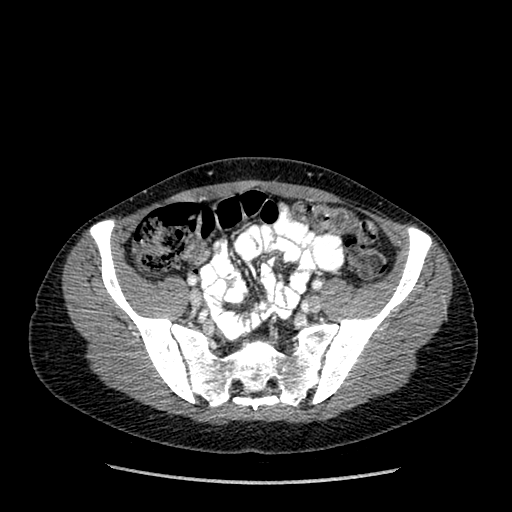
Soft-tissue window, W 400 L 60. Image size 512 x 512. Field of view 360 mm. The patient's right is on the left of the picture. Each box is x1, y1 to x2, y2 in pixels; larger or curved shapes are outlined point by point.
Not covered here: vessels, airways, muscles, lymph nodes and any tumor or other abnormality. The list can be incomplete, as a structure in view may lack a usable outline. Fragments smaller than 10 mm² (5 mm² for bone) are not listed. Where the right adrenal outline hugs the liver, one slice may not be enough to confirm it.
CT, axial slice, 16 y, girl, IV and oral contrast given.
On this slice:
Large bowel: outline [180, 201, 200, 201, 212, 206, 216, 229, 211, 236, 209, 258, 191, 272, 175, 271, 162, 277, 147, 277, 135, 268, 130, 258, 134, 230, 155, 208]; outline [298, 201, 338, 206, 353, 212, 360, 219, 370, 220, 377, 228, 377, 245, 387, 261, 385, 272, 371, 280, 357, 277, 356, 271, 348, 261, 344, 243, 338, 235, 316, 231, 294, 215, 291, 206]; area 43.6 cm²
Small bowel: outline [250, 189, 277, 196, 286, 204, 293, 218, 312, 232, 337, 236, 344, 260, 337, 269, 316, 269, 312, 273, 286, 319, 274, 311, 246, 334, 228, 339, 210, 314, 200, 271, 213, 255, 214, 239, 219, 230, 215, 202]; area 65.7 cm²
Bone: outline [106, 220, 113, 222, 110, 248, 115, 274, 132, 309, 140, 316, 167, 318, 173, 324, 200, 332, 214, 344, 209, 350, 222, 361, 243, 349, 246, 343, 253, 342, 265, 342, 284, 356, 291, 357, 299, 343, 297, 336, 304, 328, 322, 323, 338, 324, 343, 319, 364, 319, 379, 313, 392, 297, 404, 271, 409, 249, 408, 230, 420, 230, 431, 243, 413, 289, 373, 331, 358, 360, 333, 393, 315, 404, 312, 402, 317, 389, 314, 385, 306, 390, 296, 405, 282, 405, 280, 400, 272, 405, 260, 404, 255, 410, 251, 405, 237, 404, 233, 399, 273, 395, 279, 399, 273, 376, 260, 389, 248, 389, 239, 378, 233, 378, 227, 389, 228, 398, 217, 406, 211, 406, 199, 393, 192, 395, 195, 401, 191, 403, 162, 379, 133, 320, 104, 286, 100, 251, 90, 229]
Body surface (skin): outline [244, 156, 300, 160, 338, 172, 409, 212, 441, 239, 467, 284, 477, 325, 477, 356, 473, 371, 465, 386, 450, 402, 403, 427, 342, 447, 311, 453, 231, 455, 175, 449, 122, 433, 70, 407, 45, 387, 32, 367, 28, 328, 40, 284, 66, 241, 94, 216, 169, 176, 205, 162]